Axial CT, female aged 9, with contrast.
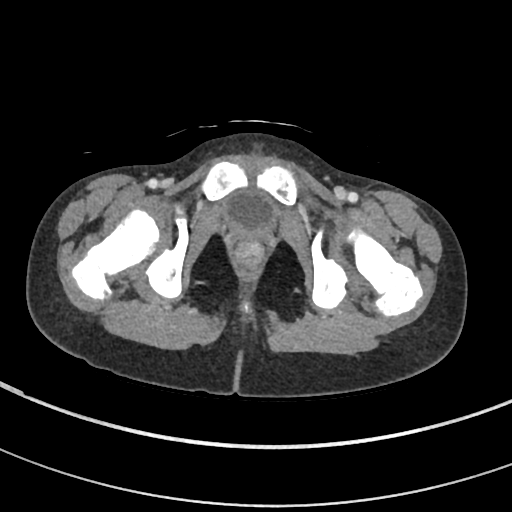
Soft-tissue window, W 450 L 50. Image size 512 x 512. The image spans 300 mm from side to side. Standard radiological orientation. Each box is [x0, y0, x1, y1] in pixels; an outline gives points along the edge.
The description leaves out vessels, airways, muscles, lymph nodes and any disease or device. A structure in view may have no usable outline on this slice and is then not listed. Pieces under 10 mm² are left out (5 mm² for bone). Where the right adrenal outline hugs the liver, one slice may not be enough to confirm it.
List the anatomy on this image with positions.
[{"structure": "right proximal femur", "location": ["outline 136,209 144,211 157,226 156,240 142,260 105,277 113,292 110,298 98,299 89,296 72,275 73,267"]},
{"structure": "urinary bladder", "location": ["[223, 188, 277, 232]"]},
{"structure": "rectum", "location": ["[233, 239, 265, 282]"]},
{"structure": "left proximal femur", "location": ["outline 355,226 358,226 380,244 397,263 413,271 422,290 422,294 415,300 413,308 391,316 384,315 378,309 375,303 378,293 372,283 357,269 353,246 346,240"]},
{"structure": "other bones", "location": ["outline 178,218 185,219 188,242 182,262 181,291 177,296 167,298 159,294 150,285 146,271 152,262 162,254 164,250 172,250 175,247 179,235 178,225 176,223 176,219", "[202, 162, 247, 200]", "[257, 166, 296, 205]", "outline 320,231 320,248 323,256 327,260 332,259 343,270 347,279 344,284 344,296 338,304 332,308 320,307 316,305 312,299 314,268 311,247 315,237"]},
{"structure": "outer skin contour", "location": ["outline 242,131 267,132 294,140 341,170 391,184 422,199 446,219 463,252 467,301 459,336 436,364 396,383 337,395 213,395 141,383 98,369 64,352 39,330 26,299 28,257 38,224 64,190 78,180 103,170 168,162 206,140"]}]